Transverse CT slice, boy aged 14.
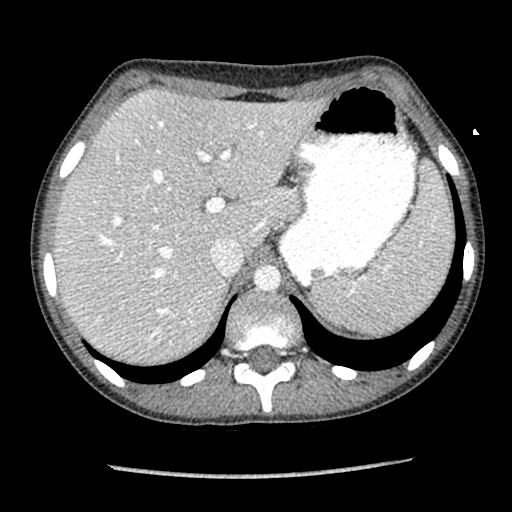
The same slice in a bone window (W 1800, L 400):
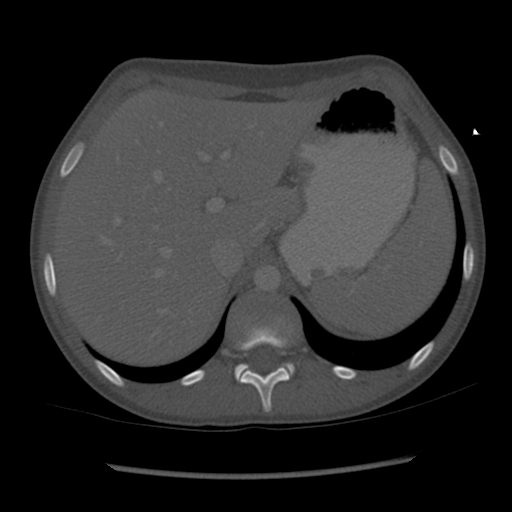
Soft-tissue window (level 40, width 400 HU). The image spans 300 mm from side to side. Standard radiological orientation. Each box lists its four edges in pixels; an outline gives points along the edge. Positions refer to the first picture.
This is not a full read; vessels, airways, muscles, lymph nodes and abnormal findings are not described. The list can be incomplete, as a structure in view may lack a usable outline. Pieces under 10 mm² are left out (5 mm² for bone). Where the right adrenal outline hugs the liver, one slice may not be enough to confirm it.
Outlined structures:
Liver: outline (152, 89) (256, 104) (275, 104) (325, 91) (329, 93) (295, 144) (275, 183) (278, 187) (290, 188) (297, 195) (298, 214) (276, 223) (248, 254) (225, 292) (209, 335) (200, 345) (166, 363) (133, 365) (95, 349) (73, 323) (59, 288) (54, 240) (65, 190) (96, 135) (122, 102) (136, 93); 169.9 cm². Right lung: outline (221, 322) (224, 323) (223, 337) (215, 352) (196, 369) (171, 381) (158, 383) (134, 381) (122, 376) (102, 359) (139, 368) (151, 368) (154, 366) (157, 367) (171, 364) (185, 358) (200, 348) (213, 335); 6.6 cm². Spinal canal at outline (260, 344) (272, 345) (279, 352) (278, 360) (273, 365) (265, 369) (261, 369) (255, 366) (248, 360) (248, 354) (251, 349). Stomach at outline (356, 84) (382, 88) (397, 103) (416, 150) (415, 191) (404, 218) (367, 267) (343, 271) (305, 288) (297, 281) (280, 251) (281, 236) (304, 210) (294, 155) (329, 99) (339, 90); 66.0 cm². The left lung is at outline (455, 202) (461, 211) (465, 232) (461, 282) (455, 302) (436, 334) (403, 361) (381, 369) (356, 369) (319, 355) (306, 338) (302, 317) (295, 302) (298, 301) (327, 332) (346, 340) (382, 340) (401, 332) (428, 310) (446, 284) (456, 250); 18.8 cm². The spleen is at outline (424, 158) (429, 159) (439, 173) (453, 226) (451, 257) (441, 286) (424, 310) (392, 332) (371, 335) (339, 325) (316, 307) (312, 291) (343, 274) (364, 274) (371, 268) (410, 216) (419, 189) (419, 163); 38.7 cm². Bones at outline (46, 254) (49, 254) (51, 256) (54, 265) (56, 277) (56, 290) (54, 295) (52, 295) (48, 291) (44, 279) (43, 267); outline (79, 142) (83, 143) (83, 152) (73, 169) (63, 177) (60, 174) (61, 165) (70, 150); outline (95, 360) (103, 363) (113, 370) (122, 380) (123, 385) (119, 386) (105, 377) (97, 368) (94, 362); left=181, top=370, right=204, bottom=386; outline (288, 363) (293, 364) (294, 370) (289, 379) (285, 381) (279, 381) (273, 386) (271, 391) (271, 408) (269, 411) (264, 410) (257, 389) (250, 383) (241, 383) (235, 378) (234, 375) (234, 369) (239, 364) (247, 364) (249, 369) (264, 377) (280, 366); outline (261, 326) (270, 328) (273, 331) (277, 330) (277, 333) (279, 335) (282, 337) (284, 336) (286, 338) (287, 340) (285, 344) (281, 347) (277, 347) (269, 343) (261, 343) (247, 350) (241, 349) (241, 344) (239, 342) (243, 343) (247, 339) (249, 335) (248, 332) (252, 328) (259, 328); left=332, top=366, right=356, bottom=380; outline (430, 342) (433, 342) (433, 347) (427, 357) (417, 367) (409, 369) (409, 363) (413, 356); outline (441, 145) (445, 147) (454, 157) (457, 163) (458, 170) (456, 174) (452, 174) (449, 172) (442, 164) (438, 153) (439, 147); outline (468, 243) (473, 250) (474, 258) (470, 276) (466, 279) (464, 277) (463, 264) (464, 250). Skin surface: outline (358, 55) (387, 58) (408, 73) (460, 144) (475, 177) (483, 222) (483, 274) (467, 324) (444, 361) (418, 386) (390, 403) (352, 417) (311, 423) (177, 425) (141, 417) (100, 394) (72, 366) (44, 320) (32, 278) (30, 235) (36, 197) (48, 164) (101, 83) (119, 65) (140, 58) (289, 64).